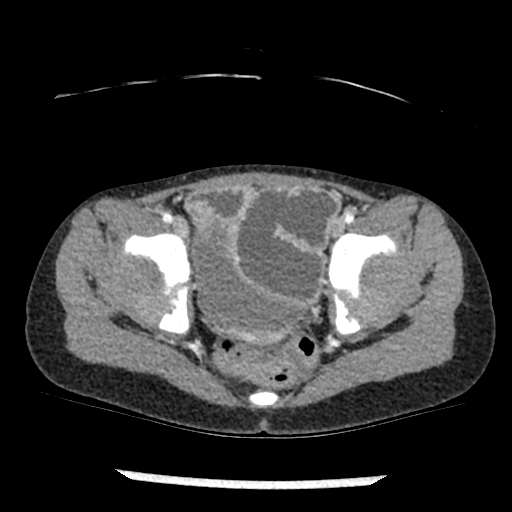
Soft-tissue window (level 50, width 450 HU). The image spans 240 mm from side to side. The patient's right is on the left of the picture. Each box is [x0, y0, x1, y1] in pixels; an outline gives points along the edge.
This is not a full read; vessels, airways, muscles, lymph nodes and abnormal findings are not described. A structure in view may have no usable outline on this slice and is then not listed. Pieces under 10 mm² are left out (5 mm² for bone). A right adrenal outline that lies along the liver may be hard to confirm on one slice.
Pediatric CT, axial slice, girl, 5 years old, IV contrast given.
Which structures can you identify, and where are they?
Small intestine: outline 230,185 255,189 267,185 316,187 340,200 340,209 329,222 323,250 323,278 315,302 303,303 280,297 255,286 238,269 227,225 218,218 199,223 193,221 184,207 184,199 189,193. Urinary bladder: outline 210,220 218,220 226,227 235,267 246,282 270,296 306,307 295,325 283,331 232,330 214,324 204,315 197,301 192,240 195,229. The rectum is at outline 296,334 306,334 314,338 319,345 319,352 309,371 289,387 283,389 265,387 225,374 216,369 213,364 214,348 222,338 237,340 260,350 283,344. Uterus and cervix: [228, 331, 286, 346]. Bones: outline 166,233 176,235 182,240 189,264 188,279 182,283 177,283 167,294 164,292 166,290 164,274 159,269 157,263 148,256 140,254 135,255 125,251 125,243 133,235 150,237; outline 183,287 187,288 186,309 188,327 185,331 181,333 162,329 159,326 159,323 164,314 170,314 172,312 172,309 175,306 171,303 171,300 173,298 177,298 176,292; [250, 392, 277, 405]; outline 350,233 363,236 386,235 395,245 395,251 388,253 381,251 365,259 358,275 359,294 357,297 351,297 351,294 344,289 336,289 332,285 329,276 332,249 341,236; outline 335,294 343,302 344,306 348,311 345,317 349,320 353,318 359,324 360,327 356,331 344,334 337,329 335,322. The skin surface is at outline 233,164 284,164 329,170 407,188 445,210 473,244 485,270 493,303 493,346 476,381 453,399 415,415 340,433 291,438 265,435 230,437 172,427 76,395 51,382 38,368 28,349 26,301 40,258 65,218 85,200 110,188.